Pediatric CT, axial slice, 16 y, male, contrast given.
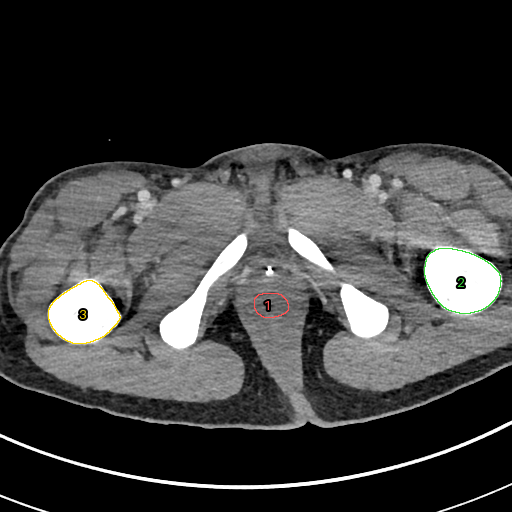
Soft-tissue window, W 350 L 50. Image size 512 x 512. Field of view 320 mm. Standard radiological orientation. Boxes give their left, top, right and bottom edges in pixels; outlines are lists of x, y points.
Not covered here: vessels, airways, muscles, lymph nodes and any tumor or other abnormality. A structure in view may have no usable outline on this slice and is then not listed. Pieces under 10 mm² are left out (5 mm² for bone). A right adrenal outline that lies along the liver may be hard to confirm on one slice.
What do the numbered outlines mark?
1: rectum
2: upper left femur
3: upper right femur
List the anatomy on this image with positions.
- Rectum: outline (262, 293) (281, 294) (287, 300) (288, 310) (285, 313) (274, 317) (261, 316) (256, 312) (254, 308) (254, 298) (258, 294)
- Upper right femur: outline (86, 280) (92, 280) (99, 284) (114, 304) (120, 318) (104, 336) (86, 343) (72, 343) (62, 338) (52, 328) (48, 319) (48, 309) (61, 294)
- Upper left femur: outline (438, 248) (469, 252) (484, 259) (499, 272) (501, 280) (499, 291) (488, 306) (470, 313) (459, 313) (446, 309) (437, 301) (426, 282) (424, 266) (428, 254)
- Remaining bones: outline (242, 234) (246, 239) (243, 253) (207, 289) (195, 340) (183, 348) (176, 348) (170, 345) (161, 336) (160, 323) (170, 312) (193, 294) (219, 255); outline (290, 229) (298, 231) (311, 240) (322, 253) (332, 268) (326, 269) (309, 260) (295, 250) (290, 244) (288, 238); outline (343, 284) (353, 286) (364, 295) (387, 308) (387, 323) (379, 333) (370, 337) (362, 337) (352, 331) (340, 295)
- Body surface (skin): outline (269, 142) (303, 146) (332, 157) (394, 144) (445, 144) (477, 152) (510, 172) (510, 368) (433, 403) (391, 417) (343, 427) (307, 425) (286, 430) (206, 429) (148, 423) (75, 405) (1, 379) (0, 245) (15, 229) (33, 196) (49, 179) (77, 166) (119, 160) (194, 166) (228, 150)